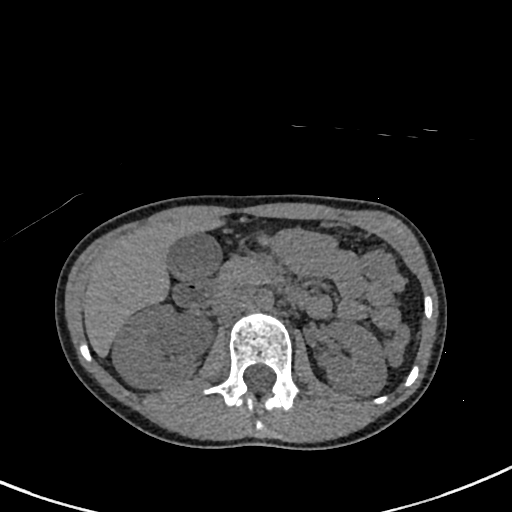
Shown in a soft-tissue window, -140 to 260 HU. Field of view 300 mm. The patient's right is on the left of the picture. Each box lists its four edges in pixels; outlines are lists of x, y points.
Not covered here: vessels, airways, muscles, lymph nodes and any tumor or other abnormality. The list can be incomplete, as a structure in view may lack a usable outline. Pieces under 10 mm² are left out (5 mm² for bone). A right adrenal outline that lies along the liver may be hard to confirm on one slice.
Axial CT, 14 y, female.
On this slice:
Liver: outline (208, 219) (224, 222) (212, 229) (178, 235) (168, 242) (163, 252) (169, 281) (166, 297) (129, 315) (115, 333) (107, 353) (101, 357) (90, 342) (84, 319) (86, 279) (98, 255) (116, 238) (146, 224)
Right kidney: outline (160, 303) (173, 306) (179, 313) (208, 319) (213, 327) (213, 338) (184, 382) (164, 389) (135, 388) (112, 363) (113, 341) (132, 315)
Gallbladder: outline (195, 233) (208, 234) (213, 237) (221, 248) (222, 258) (217, 268) (207, 277) (196, 281) (182, 281) (176, 278) (169, 270) (165, 257) (166, 250) (177, 238)
Duodenum: outline (212, 276) (217, 280) (217, 288) (211, 302) (207, 306) (202, 308) (184, 308) (175, 303) (172, 298) (172, 289) (177, 283) (198, 282); outline (278, 273) (285, 273) (289, 275) (307, 290) (310, 295) (310, 298) (303, 307) (297, 307) (276, 293) (273, 285) (276, 275)
Pancreas: outline (239, 256) (252, 256) (269, 263) (275, 270) (272, 279) (266, 283) (261, 284) (238, 284) (222, 281) (218, 275) (219, 269) (229, 260)
Spinal canal: outline (252, 364) (265, 364) (273, 369) (275, 374) (275, 381) (269, 389) (264, 391) (255, 391) (250, 389) (246, 385) (243, 377) (244, 372)
Small intestine: outline (294, 227) (335, 237) (344, 250) (357, 256) (365, 278) (380, 279) (395, 274) (404, 278) (404, 289) (393, 293) (401, 317) (393, 330) (383, 332) (368, 317) (312, 318) (306, 313) (305, 308) (315, 295) (328, 296) (338, 303) (342, 297) (337, 287) (328, 279) (307, 279) (295, 275) (257, 239) (263, 233) (272, 235)
Left kidney: outline (333, 319) (356, 322) (370, 331) (381, 343) (387, 364) (387, 381) (374, 397) (357, 397) (335, 389) (328, 382) (326, 373) (316, 364) (316, 354) (323, 350) (350, 358) (352, 356) (346, 347) (328, 332) (328, 324)
Large intestine: outline (378, 248) (386, 250) (393, 255) (397, 263) (397, 269) (394, 273) (390, 275) (373, 278) (368, 277) (364, 272) (360, 259) (360, 254) (367, 250); outline (401, 324) (404, 324) (408, 327) (409, 340) (405, 346) (403, 359) (401, 363) (398, 366) (394, 366) (389, 362) (386, 355) (385, 343) (388, 337)
Skeleton: left=80, top=345, right=90, bottom=360; outline (252, 314) (263, 314) (276, 319) (287, 332) (291, 349) (291, 380) (297, 389) (291, 406) (287, 409) (282, 406) (270, 409) (266, 407) (266, 402) (275, 395) (272, 389) (277, 376) (264, 362) (256, 361) (244, 369) (242, 379) (246, 390) (238, 398) (241, 400) (239, 405) (227, 404) (224, 396) (216, 391) (204, 391) (219, 386) (229, 377) (232, 329) (242, 318); left=375, top=397, right=385, bottom=403; left=406, top=367, right=418, bottom=385; left=425, top=297, right=431, bottom=317
Outer skin contour: outline (203, 194) (308, 194) (368, 200) (393, 208) (415, 225) (439, 267) (447, 320) (435, 373) (422, 395) (403, 415) (365, 439) (330, 449) (299, 450) (258, 445) (217, 449) (187, 447) (137, 429) (109, 409) (82, 383) (60, 344) (54, 312) (56, 285) (68, 256) (94, 228) (123, 212) (160, 200)